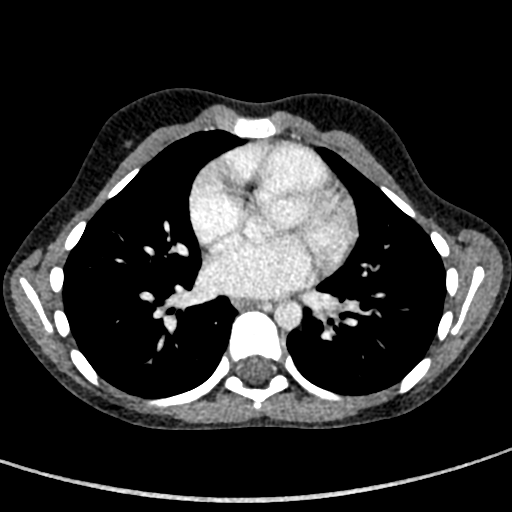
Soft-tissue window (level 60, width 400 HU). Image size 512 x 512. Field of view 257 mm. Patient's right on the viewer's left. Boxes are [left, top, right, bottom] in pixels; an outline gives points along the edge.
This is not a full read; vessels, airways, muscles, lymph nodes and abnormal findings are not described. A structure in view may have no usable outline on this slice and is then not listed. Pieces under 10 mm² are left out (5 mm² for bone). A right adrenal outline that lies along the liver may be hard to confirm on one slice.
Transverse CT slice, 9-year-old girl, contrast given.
Anatomy:
Right lung: outline 216,130 226,132 236,140 199,167 189,185 187,218 197,243 199,266 191,283 175,283 166,296 157,297 149,289 137,293 142,302 152,307 151,318 159,320 163,330 152,354 126,375 143,366 152,366 168,336 173,337 173,346 180,349 175,335 178,321 181,316 184,320 187,309 193,306 209,304 219,298 229,303 235,313 227,342 213,370 194,387 159,397 137,395 103,377 82,352 66,314 64,268 90,221 143,168 175,142 199,132 with a hole 165,217 170,221 173,238 186,239 190,249 188,258 161,256 168,248 161,226 with a hole 143,243 156,250 151,265 147,262 149,257 139,248. Right nipple region: [119, 134, 135, 151]. The heart is at outline 270,140 297,142 319,157 351,199 355,236 343,260 316,283 282,297 254,299 228,291 210,273 192,226 190,197 198,174 208,163 244,144. Esophagus at [231, 296, 259, 311]. The spinal canal is at [236, 355, 273, 385]. Left lung: outline 323,149 336,154 423,231 438,254 445,273 441,314 421,358 394,383 366,393 342,393 317,385 298,368 288,348 288,339 293,334 301,334 315,322 321,324 317,334 319,338 323,342 332,342 340,337 339,332 344,326 355,328 364,317 384,318 376,305 363,308 360,297 335,295 319,287 348,266 360,241 360,220 354,196 339,173 323,157 with a hole 367,258 373,263 380,261 382,269 367,280 353,276 360,270 357,263 with a hole 378,289 388,293 382,302 368,296 with a hole 417,301 420,303 404,314 383,308 394,304 411,305 with a hole 373,335 388,347 386,352 374,341. Bones at outline 21,278 24,278 35,292 41,304 43,312 52,327 52,330 50,332 47,331 44,327 39,314 26,295 20,283; [49, 267, 63, 291]; [54, 310, 69, 336]; [65, 222, 85, 249]; outline 72,350 78,351 85,358 95,372 97,381 96,384 91,382 72,361; outline 135,169 137,169 137,172 134,176 117,193 109,197 108,194 113,187; outline 224,356 227,358 229,368 227,372 207,392 194,400 182,404 160,406 151,403 153,401 182,394 198,387 214,373; outline 278,375 281,375 286,379 287,386 268,396 260,403 261,405 258,408 254,407 254,401 251,398 243,396 229,389 225,385 227,379 233,376 239,379 244,388 266,389 269,387 271,380; [230, 312, 281, 360]; [234, 119, 275, 138]; outline 288,356 290,357 296,370 303,378 318,388 335,395 338,397 338,399 322,398 305,388 295,379 286,368 285,361; outline 382,187 387,188 405,202 412,209 414,215 409,215 403,211 383,191; outline 427,358 430,361 427,371 409,389 403,392 400,391 401,384 404,378 421,361; [431, 232, 449, 256]; [438, 312, 452, 339]; [446, 268, 458, 295]; outline 478,266 480,266 483,269 484,276 473,295 457,333 453,334 451,330 459,319 463,303 465,301 471,285 473,271. The skin surface is at outline 171,88 205,90 248,101 321,93 367,106 396,132 420,175 436,193 488,223 510,244 510,295 479,344 442,389 401,415 350,427 156,429 128,423 92,407 50,374 24,342 1,303 1,273 29,232 72,183 107,120 129,103.